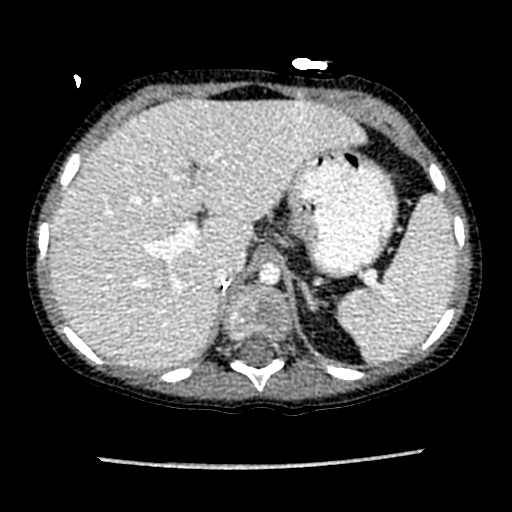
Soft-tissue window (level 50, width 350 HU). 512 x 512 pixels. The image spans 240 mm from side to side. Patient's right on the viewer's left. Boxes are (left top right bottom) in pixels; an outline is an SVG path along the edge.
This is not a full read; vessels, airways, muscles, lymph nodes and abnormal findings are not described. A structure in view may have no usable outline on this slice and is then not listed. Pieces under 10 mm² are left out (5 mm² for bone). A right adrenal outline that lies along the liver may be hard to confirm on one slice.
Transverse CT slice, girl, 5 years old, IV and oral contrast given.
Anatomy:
| Label | Position |
|---|---|
| Vertebral canal | (244 338 272 365) |
| Liver | outline M179 99L316 102L346 115L363 130L364 138L308 155L293 166L279 201L251 229L241 266L217 305L218 321L212 342L201 356L169 365L124 363L93 349L65 317L50 282V242L65 192L85 163L133 118L155 106Z; area 109.6 cm² |
| Spleen | outline M427 192L438 198L454 230L455 271L451 294L427 333L398 356L371 364L342 325L337 306L345 294L374 286L382 279L416 203Z; area 24.1 cm² |
| Stomach | outline M336 150L360 152L375 160L391 175L397 193V215L382 255L365 269L342 275L318 269L288 230L287 193L293 174L308 158Z; area 24.2 cm² |
| Left adrenal | (301 284 327 313) |
| Bone | (38 224 49 255); (61 154 79 186); outline M64 328H69L93 352L101 362L97 363L82 353L70 341L65 332L63 331Z; (163 368 189 382); outline M274 360L283 362V365L268 377L261 390H259L256 387L247 375L235 370L231 366V364L237 362L243 363L249 367L258 370L265 368Z; (328 366 361 380); outline M448 310L453 311L448 325L434 341L425 348H423V344L426 342L444 313Z; (430 164 445 190); (454 217 464 245) |
| Body surface (skin) | outline M302 64H314L334 73L366 78L397 93L427 127L461 179L478 227L482 278L471 325L456 353L435 371L391 393L328 409L242 407L206 410L169 407L120 393L72 370L49 344L34 312L26 275V238L40 186L78 125L111 91L145 75L195 68L284 71Z |